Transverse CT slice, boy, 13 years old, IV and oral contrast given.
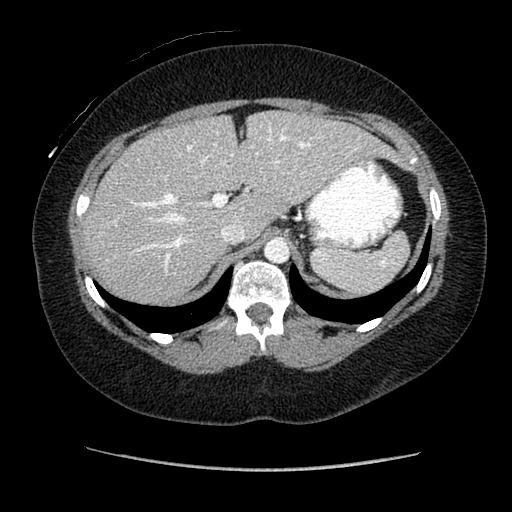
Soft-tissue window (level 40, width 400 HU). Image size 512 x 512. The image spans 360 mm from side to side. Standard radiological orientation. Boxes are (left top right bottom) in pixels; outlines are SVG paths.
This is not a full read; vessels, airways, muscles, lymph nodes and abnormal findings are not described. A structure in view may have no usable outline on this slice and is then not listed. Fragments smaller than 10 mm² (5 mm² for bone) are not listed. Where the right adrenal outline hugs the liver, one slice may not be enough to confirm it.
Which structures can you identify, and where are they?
Liver: outline M268 110L335 119L357 126L390 146L412 170L403 169L385 158L362 157L336 172L309 197L291 205L245 242L246 231L241 224H226L219 233L225 248L206 274L175 298L145 302L110 288L88 261L84 227L96 190L118 157L144 136L221 114L232 117L239 144L246 138V118Z
Right lung: outline M228 270H230L231 275L227 294L217 312L202 323L169 333L143 329L115 309L101 293L103 291L118 300L140 306L177 308L203 298Z
Right adrenal gland: (218 247 231 260)
Spinal canal: (248 303 270 320)
Left lung: outline M426 245L427 259L417 282L383 314L372 319L359 323H349L313 315L294 298L292 293L290 271L294 267L309 289L326 298L355 300L371 296L409 274L418 263Z
Stomach: outline M363 159L375 161L399 189L402 211L398 220L381 239L367 247L342 249L315 245L310 239L305 217L308 202L339 172Z
Spleen: outline M396 230H402L405 233L410 248L409 254L397 273L384 286L372 293L356 294L336 287L321 278L310 264V253L316 248L369 253L378 251L385 239Z
Bones: (76 195 89 215); outline M87 277L91 280L103 301V305L96 302L87 290Z; (151 334 172 344); outline M253 262L275 266L283 275L289 293V303L282 316L283 331L280 334H268L264 338L263 349L259 340L253 334L236 332L238 317L229 304L234 277Z with a hole M256 301L267 303L274 311L269 319L272 325L269 328L265 327L261 335L258 329L250 324V319L244 312L250 304Z; (358 318 381 331); (417 265 430 291); (430 190 440 218)
Skin surface: outline M224 44L304 46L343 56L378 72L408 95L453 143L467 164L483 203L487 226L483 286L475 313L461 337L422 374L364 405L323 421L293 424L260 420L230 427H199L146 417L110 399L75 371L52 334L40 300L32 228L40 190L57 150L103 98L133 76L170 58Z